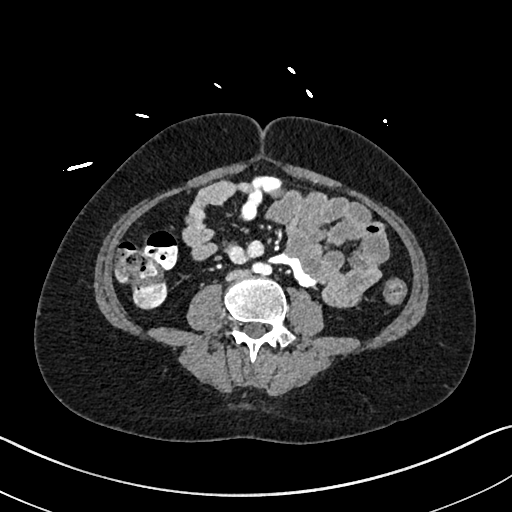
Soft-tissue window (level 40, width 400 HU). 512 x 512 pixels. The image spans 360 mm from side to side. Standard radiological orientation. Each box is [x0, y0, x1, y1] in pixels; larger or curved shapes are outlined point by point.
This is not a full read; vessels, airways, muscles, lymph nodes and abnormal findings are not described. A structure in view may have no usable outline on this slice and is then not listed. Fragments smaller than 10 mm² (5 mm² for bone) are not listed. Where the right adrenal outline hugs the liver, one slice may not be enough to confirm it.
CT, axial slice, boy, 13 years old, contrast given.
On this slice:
- Small bowel: outline 256,176 278,178 290,191 299,191 303,196 321,192 329,198 345,197 363,204 371,219 384,225 389,259 377,266 381,277 363,292 356,305 330,306 321,296 322,283 301,286 289,263 267,261 284,251 287,232 282,224 263,217 273,201 265,192 252,219 245,220 240,216 248,197 241,190 221,205 208,203 203,219 204,225 215,232 210,240 213,244 222,248 236,243 245,248 258,240 264,247 261,255 239,264 232,263 221,250 202,260 193,257 192,247 182,240 181,233 198,191 223,180 245,183 with a hole 325,238 337,246 347,239 361,241 347,258 350,270 345,274 339,271 345,261 340,250 321,252 321,241
- Large bowel: outline 162,228 171,231 177,237 177,258 174,266 164,272 165,299 158,306 144,310 134,303 132,288 115,278 114,254 120,242 131,240 139,247 149,232; [382, 278, 407, 304]
- Bone: outline 250,279 269,280 281,289 286,306 281,324 295,337 291,343 283,346 278,340 275,341 274,346 265,341 259,347 253,361 250,359 248,345 244,341 237,343 232,332 237,330 257,339 269,332 273,326 261,321 236,319 225,303 225,296 233,286 243,280
- Body surface (skin): outline 213,113 240,114 262,123 295,116 352,130 387,153 435,207 463,257 475,310 471,358 457,386 439,404 417,417 380,431 332,443 279,443 250,438 163,441 102,427 70,410 52,393 38,366 34,327 44,281 66,232 97,190 143,144 177,122